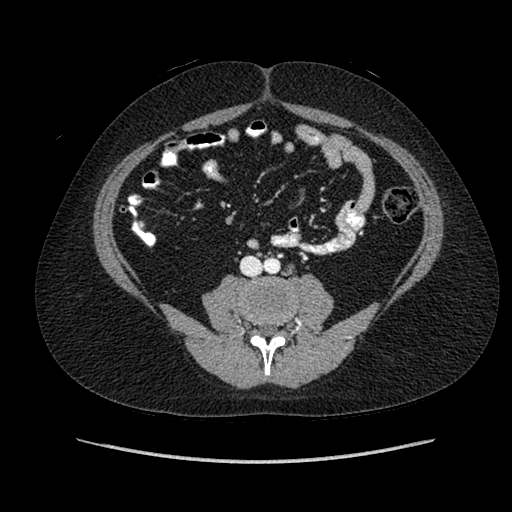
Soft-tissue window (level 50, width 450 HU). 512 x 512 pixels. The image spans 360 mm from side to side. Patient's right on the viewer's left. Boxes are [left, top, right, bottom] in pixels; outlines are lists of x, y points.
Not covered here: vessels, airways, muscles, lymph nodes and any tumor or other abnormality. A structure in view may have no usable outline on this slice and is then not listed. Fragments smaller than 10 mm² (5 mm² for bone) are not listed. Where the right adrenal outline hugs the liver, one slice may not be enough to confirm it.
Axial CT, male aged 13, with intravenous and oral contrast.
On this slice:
- Small bowel: outline 131,193 140,194 143,197 143,202 141,206 137,208 137,211 141,216 142,227 145,230 158,236 155,245 152,247 147,244 139,234 131,229 131,214 127,202 127,198; outline 231,128 237,129 240,133 237,144 226,143 224,148 215,146 200,147 193,149 189,154 181,153 175,165 166,167 161,171 161,184 158,188 149,190 142,186 140,182 142,174 159,162 162,150 168,141 198,130 213,129 226,133; outline 212,159 215,159 217,168 226,175 226,183 219,184 212,180 206,174 204,166; outline 246,236 250,238 256,237 259,240 261,248 258,250 245,248 243,243 244,238; outline 255,119 258,119 265,123 267,125 267,128 264,132 251,138 246,135 246,128; outline 297,122 328,135 338,133 345,136 363,150 372,162 375,178 374,195 365,211 365,221 358,230 355,244 351,248 316,255 299,247 274,245 268,239 273,234 286,234 286,219 294,216 298,220 301,238 305,243 327,242 338,233 338,228 332,220 334,215 350,200 357,200 362,192 362,174 358,167 353,163 343,162 340,168 331,168 318,146 307,144 295,133 294,126; [269, 129, 282, 145]; [283, 141, 295, 153]; outline 301,188 305,190 307,195 306,201 298,208 292,211 284,211 284,207
- Large bowel: [117, 204, 127, 214]; outline 397,184 408,184 412,186 418,196 418,208 413,219 410,222 402,225 391,224 381,206 382,192 388,187
- Bone: outline 255,335 258,335 263,338 267,345 273,338 279,335 285,339 283,345 278,346 272,354 268,375 266,375 264,372 264,357 260,348 251,342 252,337
- Body surface (skin): outline 222,60 263,66 294,61 319,62 344,68 373,80 400,99 433,136 475,205 493,250 499,278 497,315 489,340 474,364 456,381 421,401 362,415 325,418 247,414 241,417 182,417 142,411 104,399 76,382 54,359 38,324 34,285 44,241 76,172 102,132 135,99 182,70